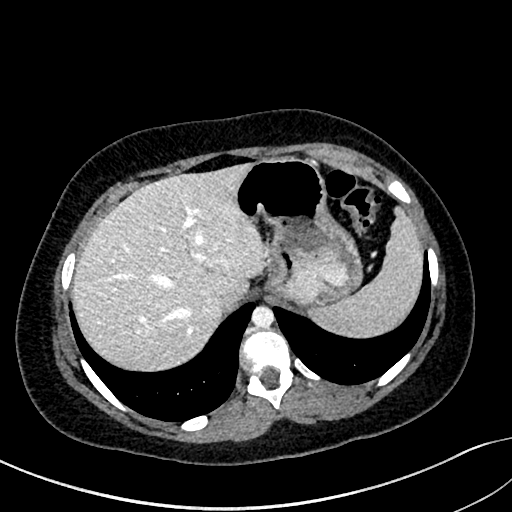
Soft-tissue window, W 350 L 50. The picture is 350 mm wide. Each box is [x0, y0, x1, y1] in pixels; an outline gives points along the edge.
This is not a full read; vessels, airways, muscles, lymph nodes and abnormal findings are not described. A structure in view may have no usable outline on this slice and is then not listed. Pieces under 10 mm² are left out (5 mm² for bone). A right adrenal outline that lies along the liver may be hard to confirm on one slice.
Transverse CT slice, girl, 10 years old, with contrast.
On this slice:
| Structure | Location |
|---|---|
| Liver | outline 245,163 249,165 236,186 234,201 255,228 264,258 261,271 248,278 250,285 245,294 222,316 202,347 177,365 157,371 133,371 105,360 85,337 72,304 76,270 92,232 123,200 152,182 |
| Right lung | outline 250,303 253,308 239,340 237,370 229,394 211,410 176,421 145,415 119,399 86,360 73,329 75,323 85,343 110,366 124,372 155,374 191,362 226,319 |
| Stomach | outline 275,158 301,159 316,168 322,180 328,213 357,244 363,280 353,291 335,301 302,305 276,295 264,286 275,270 271,254 273,227 262,218 249,217 237,202 237,192 255,163 |
| Spinal canal | outline 266,366 271,366 278,370 278,383 275,386 266,386 260,380 260,373 262,369 |
| Left lung | outline 426,273 429,279 429,304 415,342 380,375 360,383 337,383 313,371 294,352 274,312 280,308 340,338 371,340 393,332 406,321 418,301 |
| Spleen | outline 397,206 402,207 409,216 422,247 421,282 412,308 397,326 369,337 341,335 321,327 309,315 309,308 327,306 348,298 379,274 386,256 385,247 391,237 391,226 397,217 |
| Large intestine | outline 332,169 342,169 353,173 360,183 373,187 381,197 381,206 370,228 363,236 355,232 350,215 328,194 325,179 327,172 |
| Bones | outline 71,254 73,254 74,256 74,267 68,286 64,288 62,285 61,277 62,269 64,266 64,262; outline 82,360 90,367 124,409 115,406 104,397 95,387 84,370; outline 199,416 205,416 207,420 206,424 201,429 191,431 186,430 182,427 182,425 188,420; outline 258,332 272,332 277,334 283,339 287,347 289,370 292,377 291,383 283,393 279,401 279,407 277,408 266,398 251,394 248,391 250,378 253,375 257,377 266,390 275,390 280,386 280,371 277,367 267,364 260,370 254,371 253,367 255,363 251,358 246,356 247,354 244,351 245,343 253,334; outline 297,359 318,378 314,379 306,376 296,366 295,361; outline 408,354 409,358 405,365 388,382 383,385 379,385 378,384 380,378; outline 395,181 400,183 405,190 409,197 408,202 403,201 389,190 389,186; outline 430,249 435,254 438,268 437,281 434,284 430,276 428,259 428,251 |
| Skin surface | outline 282,108 325,112 374,133 418,171 447,209 467,253 475,295 471,349 454,386 430,410 385,433 309,455 237,467 190,465 105,449 60,432 41,415 28,395 18,364 15,333 18,306 30,264 71,178 95,153 139,130 |